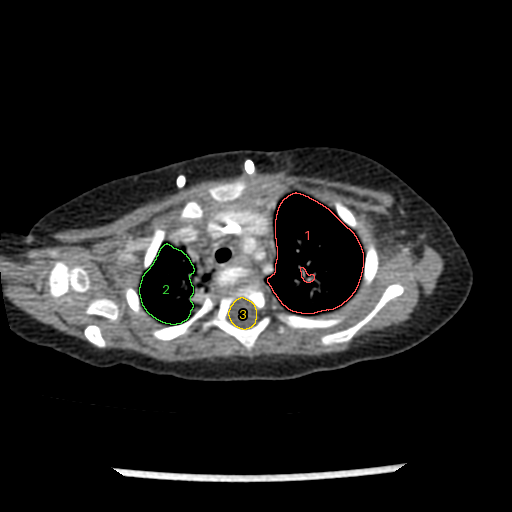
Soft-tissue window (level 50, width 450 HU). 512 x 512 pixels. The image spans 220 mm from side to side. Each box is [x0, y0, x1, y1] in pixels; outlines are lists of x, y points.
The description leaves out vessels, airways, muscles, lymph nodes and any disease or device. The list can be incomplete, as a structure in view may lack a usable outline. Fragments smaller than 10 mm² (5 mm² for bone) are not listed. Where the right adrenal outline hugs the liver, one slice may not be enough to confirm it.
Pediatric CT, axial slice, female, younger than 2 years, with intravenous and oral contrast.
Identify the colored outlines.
1: left lung
2: right lung
3: spinal canal
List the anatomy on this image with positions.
| Organ or tissue | Where |
|---|---|
| Spinal canal | [228, 297, 256, 329] |
| Right lung | outline 166,243 186,254 194,268 193,273 189,276 193,286 193,293 190,297 193,307 188,318 176,324 162,322 149,314 142,305 139,294 142,276 153,263 160,248 |
| Left lung | outline 295,192 328,208 354,233 363,252 362,272 355,291 333,309 314,313 292,311 281,303 267,282 275,271 277,258 277,210 282,200 |
| Esophagus | [234, 256, 251, 266] |
| Bones | [50, 262, 88, 296]; [84, 325, 104, 346]; [87, 300, 117, 319]; [128, 291, 137, 309]; [144, 230, 164, 266]; outline 207,297 211,301 211,307 202,315 196,318 187,327 184,333 168,340 163,340 155,336 154,333 158,330 178,326 189,321 202,308; [183, 202, 201, 217]; outline 230,298 232,299 227,309 225,320 232,326 241,330 248,330 255,327 265,318 267,318 268,320 267,324 257,335 253,344 249,347 219,326 213,323 206,325 217,317 222,300; [210, 181, 244, 204]; [219, 268, 245, 283]; [248, 292, 263, 305]; [288, 316, 338, 328]; outline 394,284 398,284 403,288 401,294 388,300 349,339 345,341 333,341 330,343 324,343 322,341 322,339 325,336 347,330 362,321 375,308 386,289; [338, 207, 354, 224]; [365, 248, 377, 282] |
| Skin surface | outline 299,148 334,148 368,158 407,185 441,219 469,265 471,280 455,310 428,333 388,353 357,357 290,375 202,377 154,373 126,363 106,367 93,365 29,341 12,328 0,268 0,243 5,234 26,235 49,212 120,178 222,152 251,150 268,153 |